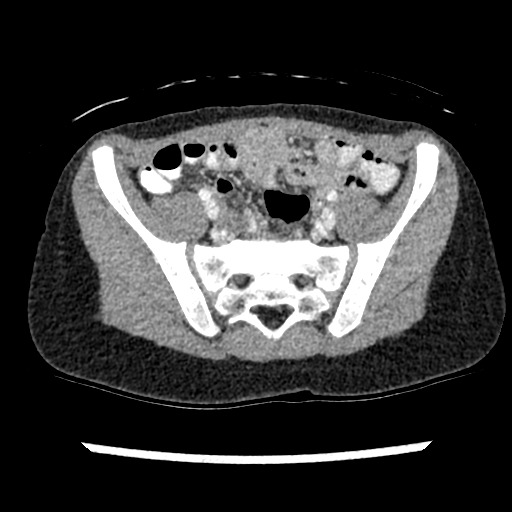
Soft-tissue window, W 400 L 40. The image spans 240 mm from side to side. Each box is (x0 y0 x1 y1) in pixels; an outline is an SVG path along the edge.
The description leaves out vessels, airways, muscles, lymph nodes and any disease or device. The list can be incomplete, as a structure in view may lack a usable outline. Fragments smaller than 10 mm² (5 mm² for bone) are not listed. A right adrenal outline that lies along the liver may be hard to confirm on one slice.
CT, axial slice, 5-year-old female, IV contrast given.
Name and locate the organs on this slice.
- Small bowel: outline M256 125L281 130L294 162H315L318 158L315 141L324 137L339 138L368 148L394 163L401 171V179L389 194L382 196L330 189L322 211L313 218L314 200L307 190L275 185L255 187L241 170L231 169L228 172L230 177L264 231V235L255 237L239 235L226 221L213 190L218 174L214 170L185 167L175 189L164 195H152L139 187L138 170L165 144L177 140L228 138Z
- Large bowel: (260 188 311 229)
- Bone: outline M104 145L112 150L118 181L132 211L142 225L161 240L186 243L187 264L204 297L211 320L217 328L214 334L201 333L190 324L153 252L104 195L97 181L92 158V152Z; outline M236 239L308 240L321 247L346 246L349 258L339 287L331 291L319 288L329 306L315 317L294 322L277 338L268 337L244 319L230 322L215 307L222 289L214 292L205 287L193 255L195 245L219 247Z with a hole M238 272L250 273L254 281L243 289L225 287L226 280Z with a hole M298 272L315 277L318 287L309 291L297 290L288 276Z with a hole M258 303H288L294 311L280 328L272 332L248 311Z; outline M423 142L433 144L439 151L433 185L392 244L371 289L360 322L338 337L332 334L328 327L335 317L357 263V245L381 241L394 228L412 192L417 168L416 149Z
- Body surface (skin): outline M264 103L319 104L417 122L434 130L456 149L479 190L506 291L501 325L488 352L461 371L382 393L349 397L292 394L220 405H193L141 397L67 375L50 365L36 348L30 333L28 289L52 193L74 153L95 133L119 124L203 107Z